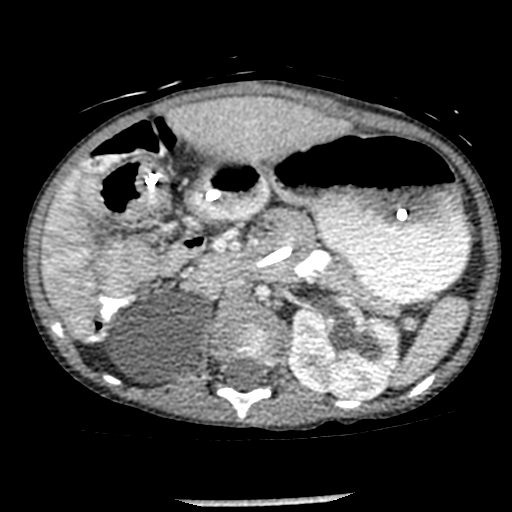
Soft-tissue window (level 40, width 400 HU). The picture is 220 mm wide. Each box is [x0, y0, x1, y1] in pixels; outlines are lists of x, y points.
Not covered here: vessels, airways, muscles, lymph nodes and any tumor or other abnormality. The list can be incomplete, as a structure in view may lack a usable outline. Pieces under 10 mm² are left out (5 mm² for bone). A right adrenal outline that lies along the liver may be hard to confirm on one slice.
Pediatric CT, axial slice, boy aged 2, with intravenous and oral contrast.
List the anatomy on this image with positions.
- Small intestine: outline 136,156 156,159 164,164 171,179 173,204 162,215 129,224 124,232 149,236 159,252 182,238 201,234 209,250 234,254 241,258 243,265 217,298 212,299 195,289 179,287 194,269 192,260 174,275 140,289 110,323 96,332 72,337 52,309 40,278 40,240 48,207 74,166 84,174 100,175; outline 315,242 331,254 331,257 319,277 309,275 305,281 300,283 277,284 259,281 249,275 250,273 258,274 265,272 288,262 293,256 294,244 308,245
- Large intestine: outline 153,114 164,114 180,138 179,147 171,155 161,158 141,154 132,155 96,174 78,168 77,163 100,141 124,126; [79, 329, 105, 342]
- Right kidney: outline 162,290 194,292 209,300 213,310 201,332 196,368 168,383 149,386 122,374 100,347 110,326 128,307
- Liver: outline 244,96 292,100 345,121 351,127 252,163 216,157 198,150 167,117 170,110 186,104
- Stomach: outline 354,131 387,132 417,138 440,151 455,168 462,210 471,232 471,250 459,279 426,301 403,305 371,294 351,274 348,264 322,243 315,230 312,212 305,207 285,203 274,191 269,203 256,217 241,222 205,221 194,216 184,205 186,188 196,183 203,167 210,162 263,164 301,146
- Spinal canal: [221, 356, 265, 391]
- Duodenum: outline 288,244 291,245 291,253 289,257 284,261 260,270 255,270 250,267 269,251
- Pancreas: [265, 208, 314, 243]; outline 335,257 342,260 346,264 349,275 371,296 382,302 401,306 403,309 400,316 390,317 376,313 359,305 352,296 322,286 319,282 321,277 332,259
- Left kidney: outline 304,307 326,319 332,342 343,349 351,348 359,341 371,318 386,318 394,323 400,352 388,384 380,394 368,400 343,399 314,391 294,376 290,369 291,323 294,314
- Spleen: outline 444,296 462,296 469,301 467,319 461,332 444,357 427,373 403,387 391,387 390,381 398,364 432,309
- Bones: [54, 325, 61, 336]; [104, 376, 117, 383]; outline 226,387 231,388 241,394 246,394 259,388 268,389 270,391 270,394 268,397 263,397 251,403 246,410 245,415 243,417 240,417 234,405 227,398 219,395 217,392 219,389; [336, 401, 359, 408]; [410, 375, 433, 396]
- Skin surface: outline 249,78 316,86 399,110 454,144 481,178 493,205 500,237 501,261 495,301 483,336 468,363 443,390 420,407 387,419 327,425 304,431 267,431 175,421 123,405 89,389 59,364 40,336 26,298 22,256 30,211 55,166 80,141 126,110 175,90